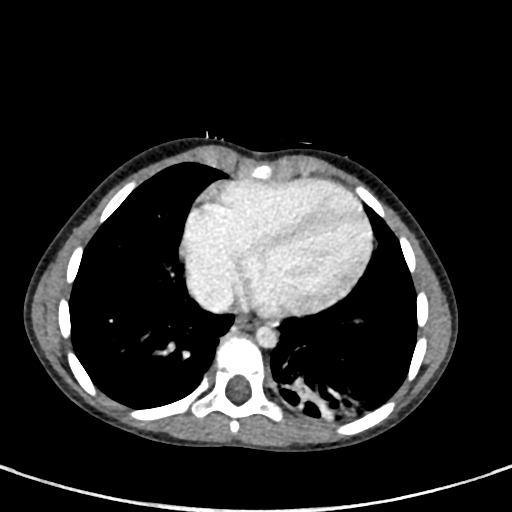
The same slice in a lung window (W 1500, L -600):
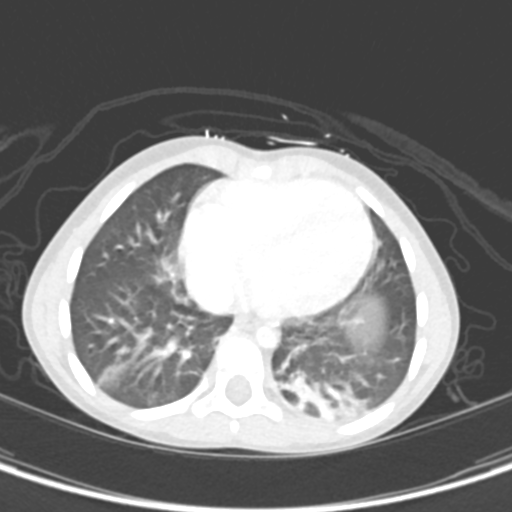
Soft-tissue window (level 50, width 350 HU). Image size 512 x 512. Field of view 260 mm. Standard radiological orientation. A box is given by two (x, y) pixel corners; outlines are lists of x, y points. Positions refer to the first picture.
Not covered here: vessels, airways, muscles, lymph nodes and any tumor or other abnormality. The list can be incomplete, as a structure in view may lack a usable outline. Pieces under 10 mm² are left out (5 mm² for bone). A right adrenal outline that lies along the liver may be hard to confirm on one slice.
CT, axial slice, female aged 6, contrast given.
On this slice:
- Right lung: outline (184, 163) (200, 164) (218, 170) (223, 176) (210, 181) (195, 194) (183, 222) (176, 258) (171, 262) (163, 257) (160, 260) (163, 274) (156, 275) (155, 279) (157, 282) (168, 280) (173, 284) (181, 281) (186, 295) (176, 296) (178, 301) (186, 304) (192, 300) (204, 312) (231, 316) (232, 321) (224, 333) (213, 339) (213, 356) (199, 382) (186, 395) (162, 405) (132, 407) (114, 399) (100, 387) (123, 367) (122, 364) (108, 367) (94, 382) (78, 358) (72, 342) (70, 299) (84, 251) (101, 226) (139, 186) (159, 172) with a hole (149, 327) (152, 334) (136, 354) (134, 334) with a hole (173, 337) (178, 340) (175, 352) (159, 361) (145, 358) (155, 347) (162, 347) with a hole (183, 347) (189, 347) (192, 356) (181, 364) (178, 351); about 58.9 cm² on this slice
- Heart: outline (304, 178) (327, 180) (342, 186) (356, 198) (364, 212) (371, 246) (367, 261) (354, 283) (333, 303) (306, 314) (261, 316) (225, 311) (203, 302) (188, 281) (183, 251) (186, 223) (201, 195) (211, 186) (225, 181) (271, 182); about 56.7 cm² on this slice
- Spinal canal: (226, 376)-(250, 402)
- Esophagus: (236, 317)-(259, 330)
- Left lung: outline (369, 210) (384, 222) (399, 243) (415, 293) (415, 344) (407, 372) (397, 388) (382, 403) (371, 408) (366, 406) (366, 399) (354, 396) (348, 383) (341, 391) (324, 382) (322, 391) (319, 382) (310, 383) (299, 369) (291, 373) (287, 381) (279, 381) (274, 376) (271, 362) (284, 324) (311, 324) (314, 316) (342, 303) (373, 263) (380, 241) (372, 226) with a hole (363, 299) (372, 300) (378, 306) (377, 332) (366, 344) (352, 337) (347, 328) (337, 322) (339, 317) (348, 319) (353, 316) with a hole (301, 343) (308, 346) (293, 355) (285, 370) (278, 374) (276, 372) (287, 355); (306, 404)-(317, 415); about 32.5 cm² on this slice
- Skeleton: (58, 301)-(69, 335); (68, 249)-(81, 280); outline (70, 355) (73, 355) (77, 359) (87, 374) (94, 389) (93, 393) (89, 393) (86, 391) (74, 375) (69, 363); outline (129, 184) (132, 185) (131, 190) (117, 207) (107, 217) (102, 219) (102, 213) (111, 199) (121, 189); outline (232, 338) (245, 339) (258, 350) (263, 368) (261, 383) (263, 394) (279, 410) (278, 419) (262, 413) (237, 417) (234, 419) (238, 427) (234, 431) (230, 427) (233, 417) (219, 410) (198, 416) (190, 405) (179, 413) (156, 419) (139, 419) (134, 416) (134, 412) (138, 410) (157, 408) (181, 400) (195, 391) (204, 381) (207, 385) (194, 401) (197, 402) (205, 397) (215, 387) (216, 376) (222, 369) (218, 363) (218, 353) with a hole (236, 373) (245, 376) (252, 389) (251, 397) (240, 406) (231, 403) (224, 393) (227, 381); (254, 166)-(269, 177); outline (386, 404) (391, 404) (392, 408) (390, 412) (377, 423) (356, 433) (342, 433) (340, 431) (340, 429) (343, 426) (362, 418); (358, 188)-(383, 213); (401, 239)-(415, 269); (410, 340)-(425, 376); (416, 294)-(427, 324)
- Outer skin contour: outline (193, 137) (217, 138) (257, 150) (302, 147) (345, 156) (377, 176) (414, 217) (449, 278) (457, 308) (457, 335) (451, 357) (435, 385) (398, 423) (358, 445) (312, 454) (172, 445) (135, 435) (88, 413) (73, 402) (46, 372) (32, 348) (24, 324) (26, 291) (45, 250) (80, 204) (118, 167) (159, 144)